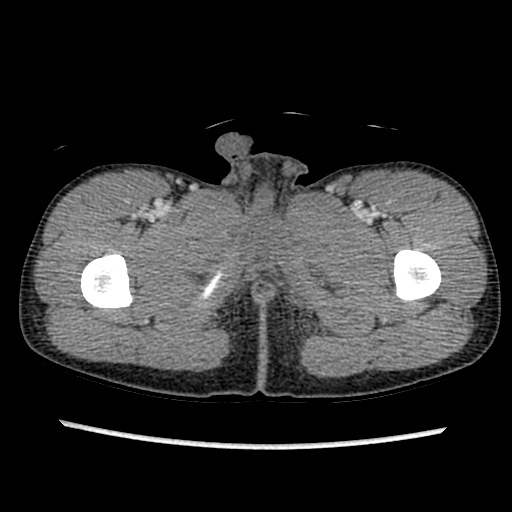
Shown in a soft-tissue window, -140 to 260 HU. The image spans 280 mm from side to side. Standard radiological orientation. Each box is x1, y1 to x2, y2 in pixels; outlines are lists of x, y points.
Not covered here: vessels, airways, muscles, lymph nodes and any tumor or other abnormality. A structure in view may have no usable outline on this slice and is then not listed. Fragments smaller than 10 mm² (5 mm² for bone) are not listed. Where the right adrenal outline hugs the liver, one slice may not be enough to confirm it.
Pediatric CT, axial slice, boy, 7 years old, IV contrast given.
Structures:
Rectum: x1=251 y1=279 x2=273 y2=306
Gonads (testes): x1=237 y1=161 x2=251 y2=179; x1=282 y1=161 x2=296 y2=175
Right proximal femur: x1=82 y1=255 x2=130 y2=307
Other bones: x1=206 y1=277 x2=217 y2=293; x1=393 y1=249 x2=441 y2=300
Skin surface: outline [230, 132, 242, 134, 262, 150, 295, 159, 311, 177, 354, 165, 412, 161, 432, 166, 457, 181, 481, 214, 497, 264, 500, 318, 495, 337, 485, 353, 471, 365, 453, 373, 384, 393, 350, 398, 300, 399, 271, 396, 187, 398, 151, 393, 78, 373, 34, 352, 20, 328, 20, 277, 34, 232, 56, 193, 83, 172, 113, 163, 154, 164, 203, 180, 215, 180, 225, 168, 218, 142]